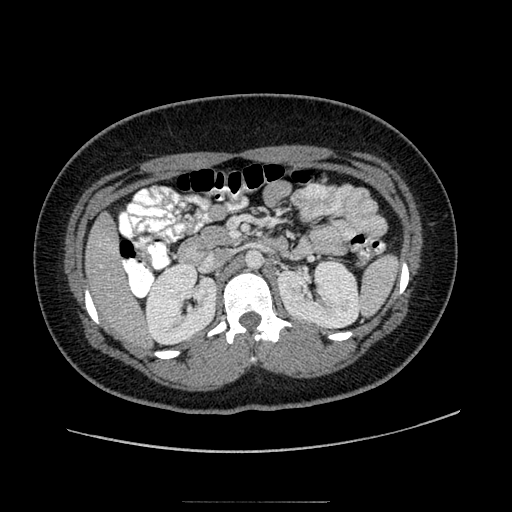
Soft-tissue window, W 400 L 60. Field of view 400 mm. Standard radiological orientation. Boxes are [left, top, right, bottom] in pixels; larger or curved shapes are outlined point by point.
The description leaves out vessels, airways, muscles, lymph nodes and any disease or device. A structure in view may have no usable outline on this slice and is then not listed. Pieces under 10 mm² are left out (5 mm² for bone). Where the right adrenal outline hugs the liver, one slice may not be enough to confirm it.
Axial CT image, female, 16 years old, IV and oral contrast given.
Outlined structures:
Spinal canal: outline 246,313 256,313 260,317 260,321 256,327 249,329 241,324 240,319. Liver: outline 102,211 109,214 115,226 127,287 142,312 153,344 150,348 135,345 119,335 108,323 91,291 86,274 85,253 92,226; about 27.4 cm² on this slice. The spleen is at outline 387,255 394,255 398,260 398,268 394,283 380,307 372,315 364,317 360,313 359,303 364,270 375,260; about 10.2 cm² on this slice. Pancreas at outline 208,226 220,226 224,228 233,242 227,245 211,246 208,241 202,236 203,229; about 3.0 cm² on this slice. The duodenum is at outline 195,237 202,238 208,245 207,252 203,260 197,265 181,261 178,259 178,251 181,244 184,241; outline 267,238 283,238 285,240 287,248 276,249 266,245 263,243 263,241; about 5.5 cm² on this slice. Small intestine: outline 154,185 166,186 184,195 202,196 213,204 242,198 246,198 248,203 222,219 205,223 194,233 175,241 169,242 145,234 124,235 118,226 119,213 136,192; outline 280,180 289,181 292,190 307,184 351,184 365,188 377,204 378,213 387,221 387,230 380,237 360,230 349,233 345,238 348,250 339,256 311,254 295,261 287,260 278,252 292,250 305,233 330,220 321,216 303,222 298,216 298,208 286,198 275,206 267,205 263,198 264,187; about 61.3 cm² on this slice. Large intestine: outline 143,236 151,236 162,240 167,247 171,263 160,271 153,272 153,281 147,293 144,297 139,298 134,293 128,280 120,250 120,239 121,237 133,238; outline 256,162 279,163 293,168 308,169 319,176 313,181 299,184 289,175 286,175 277,180 266,182 259,188 239,197 226,196 219,199 215,199 204,192 183,192 174,187 175,178 183,172 201,168 237,170; outline 357,232 363,232 371,238 381,240 386,245 386,249 383,252 373,257 366,265 361,266 357,264 356,255 348,243 349,238; about 36.9 cm² on this slice. The right kidney is at outline 176,264 192,266 197,273 197,283 205,277 214,281 215,311 211,321 200,331 181,342 163,344 156,341 149,330 146,304 150,289 157,278; about 26.7 cm² on this slice. The left kidney is at outline 324,261 335,261 344,265 357,284 358,313 353,322 343,327 325,328 295,317 286,310 280,296 277,278 281,272 285,270 295,272 311,283 315,279 317,265; about 25.1 cm² on this slice. Skeleton: outline 86,291 89,293 94,307 96,309 98,319 97,322 91,317 86,308; outline 168,350 175,350 178,352 178,354 166,359 160,358 155,354 158,351; [208, 322, 225, 336]; outline 247,273 260,277 266,283 271,297 273,312 278,318 290,324 280,329 279,337 276,341 264,340 261,337 257,340 255,339 254,337 257,334 261,334 257,328 262,318 259,313 252,311 242,314 238,318 238,322 245,331 236,333 231,343 228,343 226,339 226,333 230,329 230,324 227,320 224,291 232,279; [329, 332, 351, 340]; outline 404,264 407,267 408,280 403,291 400,292 399,284 402,266. Outer skin contour at outline 229,94 301,94 355,106 397,129 419,150 439,178 451,206 457,238 457,264 451,293 423,346 401,370 380,385 338,401 310,407 249,410 229,415 178,413 134,403 97,387 67,361 54,342 36,291 34,238 46,195 64,165 93,136 128,116 174,102.